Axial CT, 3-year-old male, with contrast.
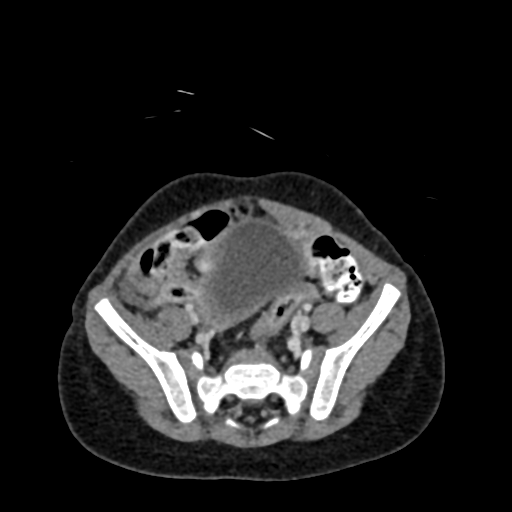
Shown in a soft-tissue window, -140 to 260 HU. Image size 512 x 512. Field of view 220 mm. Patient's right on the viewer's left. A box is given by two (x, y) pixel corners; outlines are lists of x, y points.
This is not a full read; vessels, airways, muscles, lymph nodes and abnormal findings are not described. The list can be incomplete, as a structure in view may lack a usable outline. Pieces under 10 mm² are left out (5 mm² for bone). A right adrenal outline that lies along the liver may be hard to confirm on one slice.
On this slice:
Small intestine: outline (237, 202) (249, 202) (267, 216) (237, 221) (216, 238) (214, 260) (199, 286) (199, 297) (213, 320) (212, 324) (202, 323) (189, 301) (170, 302) (150, 311) (123, 299) (117, 284) (124, 280) (129, 264) (145, 245) (207, 208). The large intestine is at outline (320, 232) (329, 232) (352, 252) (364, 279) (360, 295) (352, 304) (331, 300) (304, 300) (279, 333) (272, 337) (251, 340) (248, 331) (256, 319) (276, 298) (289, 297) (303, 283) (309, 267) (307, 240). Urinary bladder at outline (248, 219) (270, 222) (297, 235) (305, 246) (307, 268) (301, 283) (290, 294) (268, 297) (241, 319) (228, 324) (219, 323) (202, 301) (201, 285) (216, 260) (219, 236) (234, 224). The bones are at outline (104, 298) (142, 340) (159, 351) (172, 352) (175, 355) (184, 371) (191, 403) (195, 411) (195, 416) (190, 421) (183, 422) (177, 417) (159, 380) (148, 363) (109, 326) (96, 310) (95, 306); (192, 352)-(202, 368); outline (239, 364) (269, 364) (279, 373) (277, 382) (279, 384) (284, 376) (302, 378) (307, 388) (304, 398) (299, 403) (298, 410) (291, 413) (288, 410) (286, 400) (279, 393) (271, 391) (261, 398) (242, 398) (235, 393) (226, 393) (219, 399) (212, 412) (207, 411) (198, 393) (199, 380) (202, 377) (211, 379) (219, 377) (224, 384) (226, 371); (227, 420)-(240, 429); (263, 418)-(277, 428); (301, 350)-(311, 369); outline (387, 283) (399, 292) (397, 299) (348, 364) (329, 413) (323, 419) (314, 418) (310, 413) (310, 409) (326, 350) (345, 343) (359, 330) (378, 302) (384, 285). The skin surface is at outline (278, 171) (311, 174) (341, 190) (389, 239) (420, 279) (437, 318) (444, 351) (444, 385) (433, 417) (416, 438) (393, 453) (304, 479) (166, 478) (131, 471) (96, 456) (77, 440) (68, 427) (57, 385) (60, 349) (83, 282) (132, 213) (166, 183) (198, 172) (254, 175).